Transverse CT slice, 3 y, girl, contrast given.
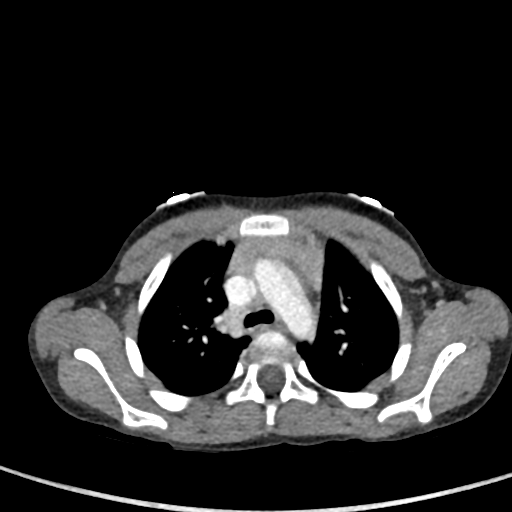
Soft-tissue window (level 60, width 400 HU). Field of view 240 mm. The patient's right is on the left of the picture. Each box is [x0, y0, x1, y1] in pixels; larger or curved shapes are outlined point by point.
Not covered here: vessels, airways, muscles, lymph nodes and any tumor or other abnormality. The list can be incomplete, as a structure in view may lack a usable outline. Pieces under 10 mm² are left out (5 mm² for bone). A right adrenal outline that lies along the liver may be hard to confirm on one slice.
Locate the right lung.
Outline 201,241 231,246 221,285 226,305 213,323 222,334 235,339 247,337 249,341 223,385 206,393 184,395 169,389 146,365 138,345 138,333 142,316 171,265 184,251.
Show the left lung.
Outline 332,243 340,246 370,276 391,308 397,325 397,345 388,367 352,390 334,389 319,382 299,351 301,344 311,346 318,334 327,252 with a hole 340,291 349,308 346,314 339,307 with a hole 343,341 349,344 340,356 337,350.
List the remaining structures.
- Vertebral canal: [257, 365, 284, 393]
- Thymus: outline 255,237 284,239 316,252 321,259 321,287 319,293 309,296 291,268 281,259 260,256 255,261 250,275 227,274 228,263 236,247 244,239
- Esophagus: [248, 324, 286, 335]
- Bone: outline 78,348 85,348 91,350 99,358 116,391 127,404 138,410 152,413 161,417 165,421 167,425 166,427 162,428 154,425 130,426 125,424 123,421 122,408 116,396 101,374 92,365 83,360 79,360 74,355 74,352; [126, 337, 143, 376]; outline 168,255 170,256 169,263 161,281 143,309 139,311 139,298 146,280 155,266; [150, 390, 188, 411]; outline 252,364 257,364 259,366 256,372 256,383 263,393 264,400 262,402 257,402 252,399 246,399 228,403 228,395 231,392 236,391 243,384 248,372 248,368; [240, 215, 288, 235]; [256, 332, 285, 346]; [267, 405, 275, 424]; outline 284,364 289,364 291,366 296,379 304,387 316,393 317,399 315,402 311,403 306,400 293,397 286,401 282,401 280,394 286,382; [298, 361, 313, 381]; outline 330,390 347,393 366,392 374,394 377,398 374,403 367,407 354,408 346,405 336,395 329,391; outline 373,263 380,266 383,269 389,277 400,298 401,314 399,316 374,278 371,269 371,265; outline 459,342 465,345 465,349 445,367 433,385 429,395 428,407 431,417 428,421 420,421 417,414 410,409 389,415 382,421 378,419 379,414 388,406 408,400 419,394 425,387 435,361 441,351 446,346; [391, 344, 410, 380]
- Body surface (skin): outline 318,190 338,192 394,216 442,274 490,290 510,303 511,359 507,367 510,371 474,413 446,427 397,443 351,440 303,447 267,447 239,453 204,453 176,449 93,425 67,413 52,398 30,354 28,336 33,320 50,301 101,276 130,233 147,216 207,192 274,196